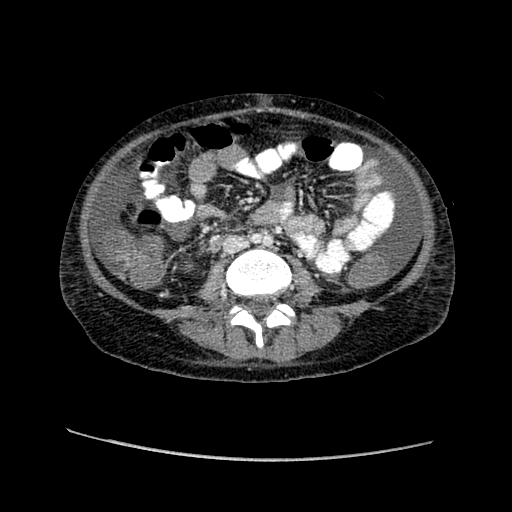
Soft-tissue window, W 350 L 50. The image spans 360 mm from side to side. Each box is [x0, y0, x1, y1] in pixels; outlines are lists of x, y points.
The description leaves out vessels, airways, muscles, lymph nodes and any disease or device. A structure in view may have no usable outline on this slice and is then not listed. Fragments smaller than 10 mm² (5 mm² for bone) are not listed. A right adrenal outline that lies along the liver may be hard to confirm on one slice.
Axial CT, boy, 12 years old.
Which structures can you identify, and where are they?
- Small intestine: outline 215,120 224,122 234,136 240,136 238,143 249,155 311,133 325,134 338,143 350,141 358,144 363,162 373,156 379,160 379,173 383,180 373,188 373,192 391,190 395,194 395,209 389,225 367,249 352,250 348,262 337,275 325,276 294,247 279,223 248,222 248,215 264,204 270,187 294,176 296,213 317,215 326,227 322,235 325,241 332,234 334,219 351,212 355,191 352,171 333,169 327,161 309,162 293,155 288,164 260,179 219,167 207,182 205,202 223,210 226,218 206,218 193,228 185,241 175,241 166,232 158,209 143,196 138,167 155,137; 91.7 cm²
- Large intestine: outline 143,206 155,209 161,218 161,226 157,235 161,241 162,279 154,287 141,289 129,282 125,264 122,261 113,261 107,255 103,239 112,228 129,234 131,216 136,209; outline 234,122 248,124 251,130 245,134 236,134 230,129 229,126 231,123; outline 367,253 375,253 380,255 385,260 387,266 387,273 383,281 379,284 372,287 355,289 349,285 347,277 354,263; 23.1 cm²
- Bones: outline 252,250 268,251 281,258 291,273 289,282 272,293 254,293 247,295 236,293 229,286 226,274 229,267 237,258; outline 234,307 238,307 242,310 245,310 260,326 263,342 263,344 260,347 256,343 256,332 253,329 241,324 232,324 231,320 237,313 236,311 233,313 231,312 231,310; outline 279,304 287,305 291,308 294,313 292,316 286,313 284,314 289,319 289,324 282,324 269,327 267,324 267,317 274,310 277,309 276,307
- Skin surface: outline 241,93 293,94 333,102 376,121 418,158 435,183 447,210 455,255 455,279 449,308 435,331 350,371 263,383 195,379 154,371 109,355 90,340 64,301 59,274 66,224 85,177 116,141 151,116 180,104